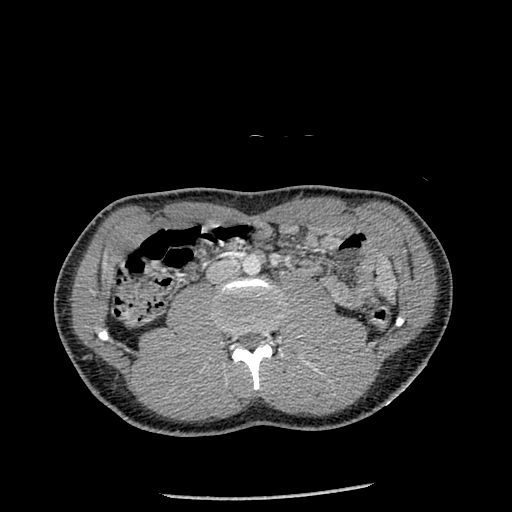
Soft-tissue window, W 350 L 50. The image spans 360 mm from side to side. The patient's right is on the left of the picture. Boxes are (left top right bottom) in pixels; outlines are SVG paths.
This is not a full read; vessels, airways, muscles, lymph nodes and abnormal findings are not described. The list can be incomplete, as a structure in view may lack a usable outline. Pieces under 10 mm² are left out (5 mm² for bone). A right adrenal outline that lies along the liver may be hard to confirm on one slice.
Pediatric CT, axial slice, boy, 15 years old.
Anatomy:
[{"structure": "small intestine", "location": ["outline M250 220L344 228L347 231L331 251V255L342 262L358 259L367 245H375L388 257L395 272L393 304L379 297L363 311L339 304L313 275L291 271L284 263L280 246L274 242L213 251L201 261L195 276L187 281L178 280L138 249L149 234L162 228Z"]},
{"structure": "large intestine", "location": ["outline M132 252L140 254L170 274L174 281L163 316L156 322L137 329L123 326L113 318L110 312L111 293L117 268L121 261Z", "(334 231 367 260)", "(366 299 391 329)"]},
{"structure": "bones", "location": ["(99 331 107 339)", "(229 280 264 287)", "outline M265 345L271 348V354L268 357H264L259 363V386L255 388L252 374L247 364L241 360H234L232 355L237 348H241L250 353H253L256 349Z"]},
{"structure": "skin surface", "location": ["outline M304 184L374 190L393 195L423 219L441 244L453 283L451 311L429 361L411 383L373 414L347 425L317 431L272 424L217 435L178 437L136 427L103 404L90 391L70 360L54 317V290L58 274L71 247L90 221L110 203L135 194L181 188L255 192Z"]}]